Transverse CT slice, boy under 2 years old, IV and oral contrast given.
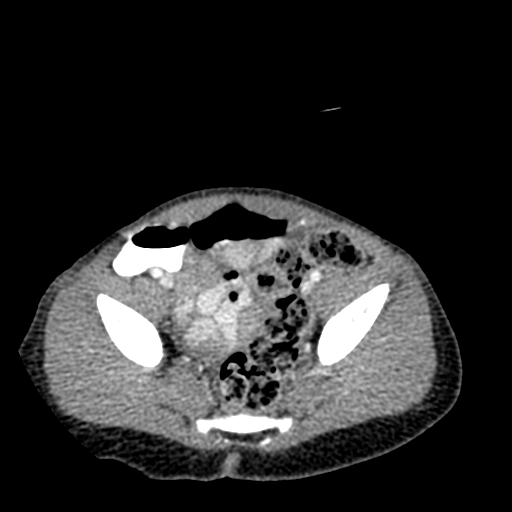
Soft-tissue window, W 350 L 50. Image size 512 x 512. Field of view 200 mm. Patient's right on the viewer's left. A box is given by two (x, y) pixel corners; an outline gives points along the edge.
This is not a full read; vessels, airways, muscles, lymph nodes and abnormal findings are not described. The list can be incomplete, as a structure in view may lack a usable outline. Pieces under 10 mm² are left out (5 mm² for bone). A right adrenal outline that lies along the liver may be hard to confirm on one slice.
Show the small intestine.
Outline (234, 201) (259, 212) (298, 220) (302, 229) (296, 239) (280, 243) (268, 251) (270, 266) (281, 280) (282, 288) (269, 299) (267, 304) (271, 312) (258, 321) (259, 331) (243, 347) (230, 349) (217, 361) (205, 362) (188, 352) (172, 327) (176, 280) (184, 269) (186, 250) (191, 241) (190, 223).
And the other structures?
- Large intestine: outline (174, 222) (185, 222) (189, 229) (189, 239) (183, 253) (181, 268) (178, 271) (169, 272) (158, 264) (150, 265) (139, 273) (129, 275) (121, 275) (114, 270) (112, 260) (131, 232) (149, 223) (167, 225); outline (334, 227) (348, 233) (369, 256) (370, 262) (345, 271) (316, 269) (301, 283) (300, 291) (314, 315) (314, 343) (310, 363) (298, 384) (283, 404) (270, 411) (224, 404) (214, 389) (220, 364) (231, 352) (245, 350) (260, 333) (261, 322) (274, 313) (270, 302) (285, 287) (284, 280) (274, 268) (271, 252) (300, 240) (305, 232) (327, 231)
- Skeleton: outline (100, 294) (113, 298) (131, 308) (153, 325) (162, 348) (162, 356) (158, 363) (152, 367) (146, 367) (128, 358) (117, 347) (104, 325) (97, 306) (97, 297); (197, 414)-(291, 432); outline (381, 284) (387, 284) (388, 291) (370, 328) (344, 357) (331, 364) (323, 364) (318, 355) (318, 343) (326, 323) (354, 300)
- Outer skin contour: outline (239, 187) (276, 189) (311, 200) (387, 238) (418, 263) (445, 310) (461, 357) (459, 392) (450, 409) (435, 424) (388, 453) (320, 475) (282, 481) (174, 481) (142, 475) (98, 455) (59, 419) (34, 383) (23, 356) (24, 337) (48, 286) (101, 240) (138, 221) (162, 203) (196, 190)